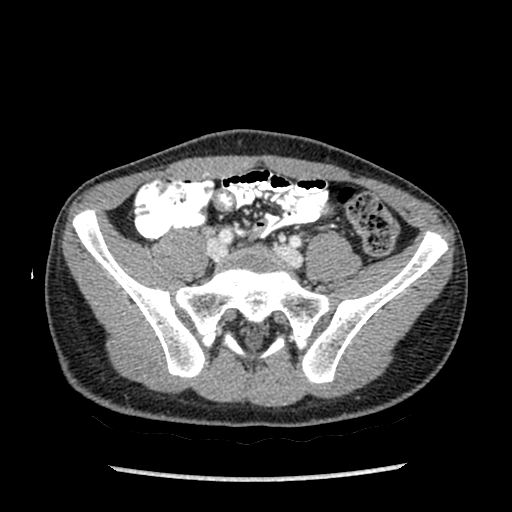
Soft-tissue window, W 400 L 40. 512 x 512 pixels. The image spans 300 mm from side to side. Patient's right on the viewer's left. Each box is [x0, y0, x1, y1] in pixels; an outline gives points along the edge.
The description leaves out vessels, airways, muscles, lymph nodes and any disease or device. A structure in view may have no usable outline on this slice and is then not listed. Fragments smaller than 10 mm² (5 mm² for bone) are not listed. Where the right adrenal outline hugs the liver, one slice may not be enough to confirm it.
CT, axial slice, 12-year-old male, with intravenous and oral contrast.
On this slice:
Small bowel: outline 258,168 268,168 294,182 308,178 325,179 329,191 327,200 335,206 335,213 313,221 279,227 263,238 248,243 247,238 235,230 250,230 265,212 280,216 281,208 270,201 255,198 251,204 243,204 233,211 220,212 214,208 212,197 221,186 223,176
Large bowel: outline 160,177 213,181 215,188 207,203 207,220 194,227 173,226 155,238 141,235 133,220 134,198 143,181; outline 342,185 371,191 383,202 399,223 400,230 397,244 388,255 375,258 363,252 361,238 353,228 345,208 337,204 335,200 336,193
Bone: outline 86,210 93,210 104,243 123,271 139,284 169,293 176,317 193,336 203,353 203,365 194,376 170,373 161,342 138,305 83,244 73,220; outline 231,269 257,274 285,272 303,289 327,298 328,309 312,326 304,346 300,347 292,337 293,328 283,311 275,309 255,321 236,307 224,310 215,325 212,342 209,345 204,343 204,336 177,302 176,294 181,288 201,286 216,274; [225, 334, 242, 353]; [262, 338, 283, 357]; outline 428,231 438,234 447,244 447,249 420,276 366,320 345,347 331,381 311,381 303,370 302,361 314,342 330,325 339,304 346,299 369,295 393,279 414,256
Body surface (skin): outline 241,128 304,136 346,150 419,187 454,220 467,263 467,302 463,323 442,368 409,398 371,415 323,425 219,427 160,422 117,413 86,398 66,379 54,351 44,303 44,271 50,238 65,201 83,183 102,172 204,134